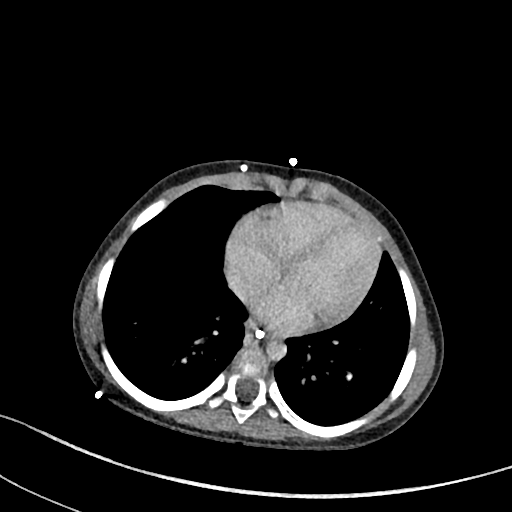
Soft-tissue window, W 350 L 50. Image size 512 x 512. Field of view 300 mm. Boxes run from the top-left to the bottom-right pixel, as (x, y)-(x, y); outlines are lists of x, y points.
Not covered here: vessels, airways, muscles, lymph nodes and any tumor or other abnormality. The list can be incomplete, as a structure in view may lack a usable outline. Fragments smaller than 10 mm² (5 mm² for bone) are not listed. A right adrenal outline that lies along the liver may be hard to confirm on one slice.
CT, axial slice, 3-year-old boy, with contrast.
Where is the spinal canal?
At (235, 378)-(259, 402).
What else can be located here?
- Right lung: outline (201, 186) (218, 186) (240, 192) (270, 192) (274, 199) (241, 212) (223, 242) (221, 273) (225, 285) (246, 314) (241, 322) (243, 336) (239, 348) (202, 389) (186, 397) (162, 399) (133, 383) (116, 364) (104, 332) (104, 299) (114, 265) (137, 230) (175, 200) with a hole (213, 329) (220, 333) (202, 347) (196, 347) (196, 355) (185, 366) (179, 363) (171, 366) (173, 359) (183, 355) (194, 339)
- Heart: outline (286, 200) (315, 201) (344, 210) (370, 230) (381, 249) (373, 280) (347, 318) (322, 330) (293, 336) (280, 335) (253, 314) (229, 287) (223, 270) (226, 244) (239, 219) (260, 206)
- Esophagus: (245, 320)-(269, 347)
- Left lung: outline (384, 253) (399, 277) (409, 319) (401, 368) (387, 394) (364, 413) (342, 423) (313, 423) (301, 417) (286, 402) (274, 374) (278, 363) (288, 354) (287, 340) (325, 332) (348, 320) (368, 295) with a hole (364, 342) (368, 351) (356, 352) (354, 350) with a hole (307, 351) (312, 353) (312, 361) (305, 370) (301, 370) (295, 363) (301, 364) with a hole (345, 367) (354, 373) (355, 378) (348, 390) (343, 379) with a hole (311, 373) (318, 377) (316, 384) (309, 379)
- Skeleton: outline (110, 261) (112, 263) (111, 270) (107, 279) (103, 295) (99, 297) (98, 279) (103, 267); outline (105, 353) (108, 354) (118, 370) (129, 382) (145, 394) (158, 400) (176, 401) (192, 397) (207, 388) (219, 376) (223, 377) (223, 384) (202, 403) (183, 409) (174, 409) (168, 411) (153, 409) (133, 397) (116, 381) (106, 364) (104, 358); outline (157, 202) (163, 203) (161, 209) (141, 225) (134, 227) (134, 223) (140, 214); (210, 399)-(221, 407); (224, 376)-(236, 401); (233, 407)-(252, 421); outline (260, 383) (263, 383) (267, 389) (272, 384) (275, 384) (281, 398) (289, 409) (303, 420) (316, 426) (330, 427) (360, 420) (362, 422) (355, 428) (340, 435) (330, 437) (313, 435) (299, 429) (285, 418) (268, 392) (265, 395) (265, 401) (261, 405) (254, 408) (253, 403) (259, 393); (269, 410)-(277, 417); outline (410, 352) (414, 352) (415, 354) (413, 370) (404, 388) (397, 396) (393, 397) (392, 391) (402, 370) (406, 358); outline (401, 272) (403, 272) (406, 275) (413, 291) (415, 299) (415, 317) (413, 320) (410, 316) (408, 309) (408, 304) (401, 278)
- Outer skin contour: outline (219, 160) (250, 160) (334, 174) (372, 195) (401, 226) (437, 309) (443, 337) (443, 358) (437, 380) (424, 402) (390, 434) (360, 447) (327, 451) (228, 443) (152, 423) (110, 403) (94, 386) (78, 353) (72, 325) (76, 293) (88, 264) (117, 222) (157, 182) (188, 166)